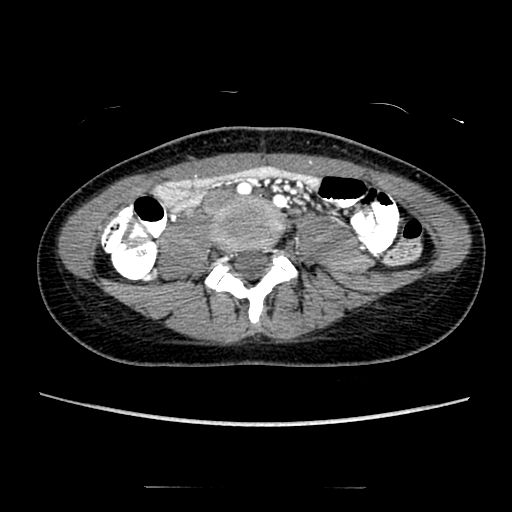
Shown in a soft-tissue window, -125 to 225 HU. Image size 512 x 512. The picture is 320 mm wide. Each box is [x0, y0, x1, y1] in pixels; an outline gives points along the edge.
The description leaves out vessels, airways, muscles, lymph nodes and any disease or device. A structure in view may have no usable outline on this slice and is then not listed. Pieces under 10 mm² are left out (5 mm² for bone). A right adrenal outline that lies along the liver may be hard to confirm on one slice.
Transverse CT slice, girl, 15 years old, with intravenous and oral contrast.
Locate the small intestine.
Outline 259,166 274,166 305,175 348,176 365,180 390,195 398,206 399,225 394,242 382,251 372,251 350,223 352,216 362,208 360,206 327,201 304,183 279,175 241,177 214,185 198,205 177,213 172,213 153,189 154,185 167,180 211,178; 23.6 cm².
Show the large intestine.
Outline 143,194 157,196 167,211 167,221 156,240 157,274 152,281 137,281 125,277 99,244 99,237 110,219; [382, 215, 424, 267]; 21.6 cm².
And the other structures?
Bones: outline 279,256 284,256 294,267 296,273 289,279 277,283 264,297 259,318 255,322 252,322 249,318 248,311 250,303 246,297 237,297 228,291 217,291 206,283 206,279 212,270 218,264 221,264 225,266 227,271 238,279 246,289 253,288 271,269 273,260
Skin surface: outline 224,126 290,126 336,134 408,162 453,190 477,216 485,241 481,283 461,322 436,344 409,357 344,367 142,367 106,359 72,338 48,311 37,279 38,246 53,214 75,191 111,166 181,136